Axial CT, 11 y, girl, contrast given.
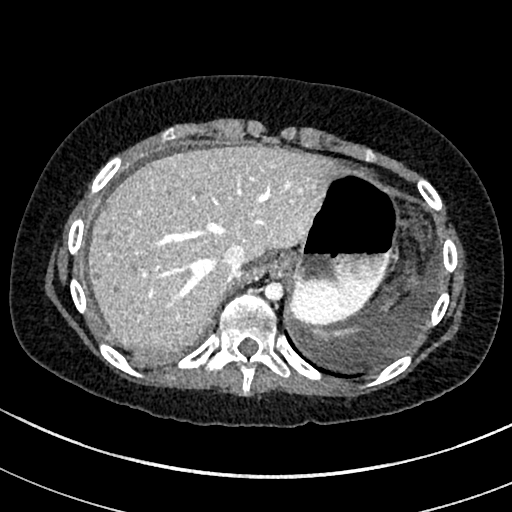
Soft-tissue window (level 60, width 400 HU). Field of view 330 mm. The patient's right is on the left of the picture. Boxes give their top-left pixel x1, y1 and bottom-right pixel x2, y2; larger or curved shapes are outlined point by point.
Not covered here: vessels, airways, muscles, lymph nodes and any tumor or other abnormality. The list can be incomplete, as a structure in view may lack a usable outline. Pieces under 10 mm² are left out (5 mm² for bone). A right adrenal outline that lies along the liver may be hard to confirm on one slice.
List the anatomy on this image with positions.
Spinal canal: x1=239 y1=339 x2=257 y2=356
Esophagus: x1=279 y1=257 x2=292 y2=270
Liver: outline [237, 146, 306, 154, 341, 165, 346, 171, 328, 181, 297, 244, 268, 249, 248, 261, 241, 245, 230, 245, 224, 251, 220, 260, 230, 264, 230, 273, 204, 328, 192, 342, 164, 354, 146, 355, 129, 350, 108, 325, 90, 278, 90, 246, 105, 202, 130, 175, 150, 162, 193, 150]; about 133.3 cm² on this slice
Spleen: x1=312 y1=327 x2=361 y2=338; about 1.5 cm² on this slice
Stomach: outline [348, 173, 365, 176, 391, 193, 399, 213, 397, 235, 385, 278, 369, 301, 347, 320, 327, 326, 309, 326, 291, 316, 288, 299, 310, 221, 330, 181]; about 49.8 cm² on this slice
Skeleton: x1=68 y1=220 x2=83 y2=253; x1=70 y1=280 x2=86 y2=312; outline [115, 158, 118, 158, 120, 160, 120, 165, 118, 169, 103, 187, 93, 192, 92, 184, 96, 176, 110, 161]; outline [102, 345, 109, 346, 119, 353, 125, 359, 127, 364, 140, 376, 125, 372, 110, 363, 101, 353, 100, 347]; x1=163 y1=129 x2=175 y2=139; outline [244, 295, 262, 300, 273, 313, 275, 319, 273, 351, 286, 366, 289, 375, 277, 377, 275, 372, 263, 362, 251, 362, 250, 358, 258, 350, 258, 344, 249, 336, 237, 346, 238, 351, 246, 359, 244, 362, 232, 360, 218, 369, 207, 368, 208, 363, 222, 349, 220, 341, 204, 363, 192, 368, 179, 367, 178, 363, 211, 335, 221, 340, 222, 313, 230, 302]; x1=242 y1=366 x2=254 y2=392; outline [282, 336, 284, 336, 290, 347, 305, 362, 319, 373, 320, 376, 318, 379, 311, 379, 301, 374, 288, 362, 276, 346, 278, 338]; x1=366 y1=151 x2=373 y2=159; outline [406, 356, 409, 357, 410, 362, 403, 371, 385, 381, 374, 385, 369, 385, 375, 381, 389, 365, 400, 358]; outline [421, 180, 427, 182, 438, 195, 441, 201, 441, 207, 439, 209, 433, 208, 421, 194, 418, 189, 418, 183]; outline [444, 293, 448, 296, 448, 304, 441, 319, 434, 325, 432, 324, 431, 313, 436, 302]; x1=443 y1=240 x2=457 y2=271
Outer skin contour: outline [217, 74, 291, 78, 342, 86, 377, 96, 427, 122, 468, 161, 483, 184, 497, 219, 503, 251, 503, 300, 491, 345, 479, 366, 461, 384, 406, 411, 352, 423, 277, 429, 197, 425, 156, 417, 94, 395, 55, 375, 23, 349, 14, 332, 9, 307, 12, 256, 30, 196, 56, 149, 84, 119, 119, 96, 167, 80]